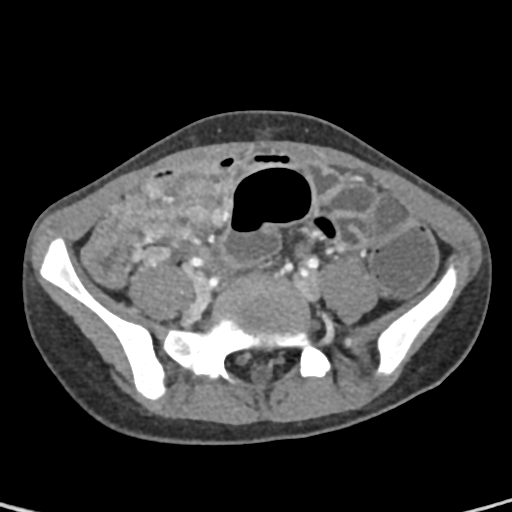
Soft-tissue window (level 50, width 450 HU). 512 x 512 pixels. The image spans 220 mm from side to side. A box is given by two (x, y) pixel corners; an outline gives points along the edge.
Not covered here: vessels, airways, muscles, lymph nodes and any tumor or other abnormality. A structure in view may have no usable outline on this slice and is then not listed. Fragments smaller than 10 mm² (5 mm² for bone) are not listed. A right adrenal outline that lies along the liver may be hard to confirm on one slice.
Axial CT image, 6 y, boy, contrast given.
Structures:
| Label | Position |
|---|---|
| Large intestine | outline (119, 205) (126, 207) (128, 216) (129, 240) (126, 252) (128, 273) (127, 279) (121, 287) (111, 288) (97, 281) (89, 273) (81, 260) (80, 252) (90, 239) (98, 222) (111, 215); outline (270, 166) (292, 168) (308, 178) (314, 192) (311, 212) (303, 221) (278, 230) (281, 247) (273, 255) (246, 267) (232, 267) (225, 261) (218, 246) (218, 240) (228, 224) (232, 190) (248, 172); (294, 241)-(310, 259); outline (383, 192) (397, 196) (427, 227) (437, 246) (438, 260) (433, 275) (420, 290) (407, 297) (384, 297) (374, 286) (370, 274) (372, 211) (376, 199) |
| Small intestine | outline (257, 151) (284, 151) (318, 160) (347, 180) (372, 188) (376, 194) (370, 212) (369, 246) (347, 250) (320, 235) (310, 224) (316, 200) (314, 184) (303, 170) (286, 164) (254, 167) (242, 174) (231, 188) (228, 206) (222, 212) (219, 226) (201, 224) (185, 239) (152, 238) (144, 234) (131, 241) (126, 191) (138, 179) (165, 166); (144, 245)-(170, 261) |
| Bones | outline (58, 238) (63, 241) (75, 274) (86, 291) (114, 315) (139, 325) (148, 332) (154, 355) (163, 371) (164, 392) (157, 398) (146, 397) (137, 389) (130, 363) (114, 331) (84, 303) (42, 276) (40, 270) (44, 258) (50, 244); outline (222, 320) (229, 320) (244, 333) (259, 338) (257, 344) (231, 351) (224, 357) (223, 365) (228, 378) (220, 374) (216, 377) (211, 377) (208, 374) (197, 374) (190, 367) (186, 367) (175, 360) (164, 348) (165, 339) (172, 330) (205, 335); outline (300, 333) (304, 334) (308, 344) (320, 351) (329, 363) (329, 368) (322, 376) (302, 375) (300, 371) (300, 361) (304, 349) (302, 345) (279, 345) (274, 340) (275, 336) (295, 336); outline (450, 268) (455, 272) (455, 285) (446, 304) (420, 329) (395, 368) (390, 373) (379, 372) (381, 356) (378, 340) (382, 333) (424, 299) |
| Skin surface | outline (244, 110) (290, 111) (328, 121) (461, 204) (480, 226) (490, 254) (491, 285) (481, 329) (464, 359) (436, 386) (349, 427) (308, 437) (239, 445) (168, 444) (121, 434) (95, 420) (70, 397) (43, 360) (30, 335) (22, 299) (22, 262) (29, 233) (40, 215) (56, 201) (158, 140) (202, 118) |